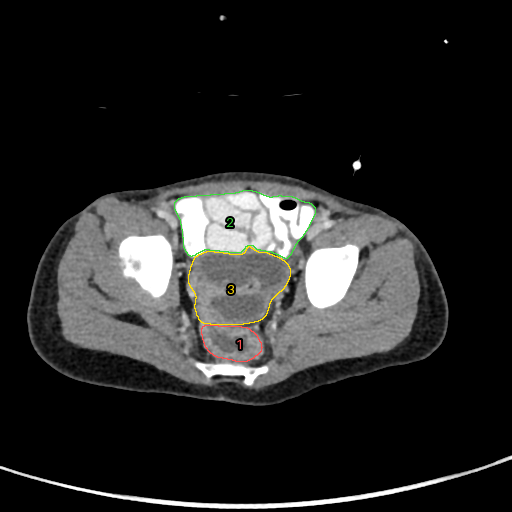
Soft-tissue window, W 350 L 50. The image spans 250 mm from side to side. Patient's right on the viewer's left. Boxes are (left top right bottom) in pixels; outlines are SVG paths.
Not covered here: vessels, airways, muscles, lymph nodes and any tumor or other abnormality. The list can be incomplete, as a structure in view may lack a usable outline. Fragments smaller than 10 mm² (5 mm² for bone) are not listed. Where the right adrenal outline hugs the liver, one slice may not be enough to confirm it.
CT, axial slice, 3 y, boy, with contrast.
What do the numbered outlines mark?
1: rectum
2: small intestine
3: large intestine
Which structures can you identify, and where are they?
| Structure | Location |
|---|---|
| Small intestine | outline M242 190L270 197L292 196L315 207L309 227L291 254L284 258L248 245L241 252L205 249L188 255L183 247L174 202L184 196Z |
| Large intestine | outline M248 246L277 256L288 264L290 276L286 285L271 300L266 315L258 321L243 324L201 322L194 308L196 297L188 283L194 257L206 251L241 254Z |
| Rectum | (201 325 262 361) |
| Bones | (120 236 171 296); outline M201 364L208 368L218 364H229L233 366L244 367L251 372L259 368H265L266 370L258 374L250 383H247L245 381L244 376L241 374L228 375L216 373L212 375H207L199 367Z; outline M347 245H352L357 249V265L345 293L338 301L331 305L325 307L314 305L308 297L306 290V265L308 260L317 250L341 248Z |
| Skin surface | outline M218 172H267L297 178L382 210L404 224L429 255L445 293L447 327L441 342L417 361L331 383L271 405H242L116 389L74 379L51 367L36 352L30 339L28 301L38 263L56 231L71 216L107 194L152 188Z |